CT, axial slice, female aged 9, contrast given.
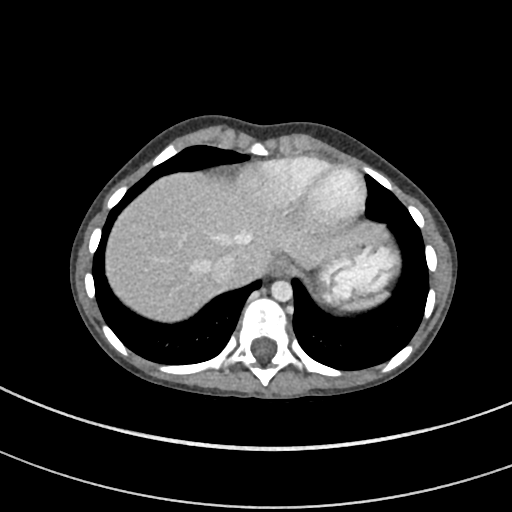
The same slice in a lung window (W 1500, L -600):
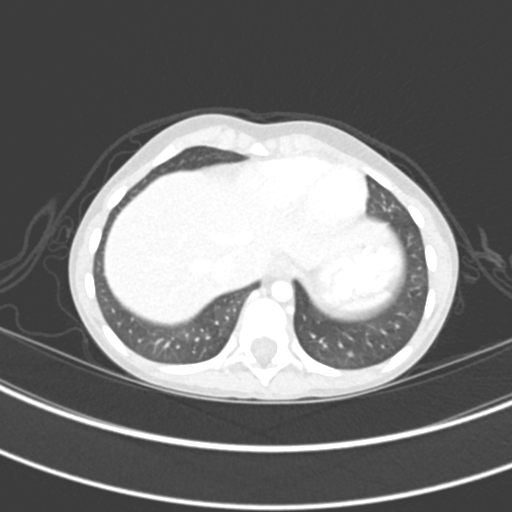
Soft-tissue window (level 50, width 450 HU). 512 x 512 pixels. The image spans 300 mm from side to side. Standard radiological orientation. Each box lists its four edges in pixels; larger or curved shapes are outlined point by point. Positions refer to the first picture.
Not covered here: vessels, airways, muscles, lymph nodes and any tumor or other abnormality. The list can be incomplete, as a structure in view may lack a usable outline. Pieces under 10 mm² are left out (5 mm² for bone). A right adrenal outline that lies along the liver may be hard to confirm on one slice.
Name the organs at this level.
Spinal canal, right lung, left lung, heart, esophagus, liver, spleen and stomach.
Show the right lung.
Outline (191, 146) (231, 150) (245, 158) (233, 163) (167, 173) (135, 196) (116, 216) (107, 235) (103, 252) (107, 283) (115, 297) (130, 311) (152, 322) (168, 325) (188, 320) (221, 294) (257, 281) (260, 284) (247, 296) (235, 327) (216, 355) (196, 363) (159, 363) (127, 347) (108, 325) (96, 299) (92, 267) (110, 211) (153, 168); 31.4 cm².
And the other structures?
Spinal canal: left=250, top=337, right=276, bottom=361
Left lung: outline (367, 176) (390, 191) (417, 225) (427, 266) (427, 296) (417, 329) (394, 355) (361, 369) (336, 369) (312, 358) (298, 342) (292, 323) (292, 283) (294, 279) (298, 280) (318, 307) (336, 317) (360, 316) (390, 298) (402, 273) (402, 253) (387, 225) (366, 214); 35.8 cm²
Heart: outline (292, 155) (338, 160) (363, 176) (363, 209) (346, 228) (336, 233) (315, 233) (295, 227) (261, 210) (234, 182) (237, 171) (247, 162); 26.9 cm²
Esophagus: left=269, top=256, right=290, bottom=277; 1.3 cm²
Liver: outline (176, 173) (225, 176) (255, 208) (309, 234) (336, 235) (360, 222) (369, 222) (385, 227) (390, 239) (347, 246) (308, 268) (300, 266) (286, 253) (276, 254) (267, 262) (263, 275) (216, 293) (187, 317) (176, 321) (154, 319) (131, 308) (114, 291) (105, 270) (106, 245) (114, 224) (128, 205) (157, 180); 72.5 cm²
Spleen: outline (385, 290) (389, 292) (389, 296) (381, 303) (368, 309) (359, 311) (343, 311) (335, 307) (341, 304) (372, 298); 1.7 cm²
Stomach: outline (374, 242) (391, 242) (397, 248) (400, 263) (393, 280) (382, 291) (369, 297) (340, 303) (323, 303) (316, 295) (306, 272) (338, 252); 14.3 cm²
Bones: left=85, top=274, right=94, bottom=297; left=89, top=228, right=100, bottom=252; left=103, top=326, right=126, bottom=354; left=107, top=187, right=125, bottom=207; left=153, top=145, right=176, bottom=165; outline (232, 337) (235, 339) (235, 345) (227, 353) (225, 358) (217, 368) (207, 367) (188, 374) (169, 373) (161, 369) (162, 367) (167, 366) (198, 364) (211, 360) (221, 353); outline (264, 298) (275, 302) (282, 310) (285, 317) (284, 330) (288, 340) (287, 349) (301, 365) (299, 366) (293, 362) (287, 363) (269, 379) (266, 385) (260, 381) (251, 368) (256, 367) (263, 370) (278, 366) (272, 362) (277, 352) (277, 343) (274, 339) (267, 335) (255, 337) (250, 344) (250, 351) (255, 361) (249, 364) (241, 360) (228, 361) (240, 346) (240, 332) (246, 309) (252, 302); left=251, top=144, right=267, bottom=155; outline (294, 340) (311, 359) (324, 366) (327, 366) (338, 371) (339, 375) (330, 376) (309, 371) (292, 347) (292, 343); outline (364, 168) (369, 168) (383, 176) (389, 182) (391, 188) (390, 189) (381, 184); left=383, top=346, right=411, bottom=371; left=408, top=206, right=424, bottom=227; left=425, top=290, right=435, bottom=317; left=426, top=246, right=436, bottom=270
Skin surface: outline (205, 115) (228, 116) (257, 124) (311, 122) (329, 126) (374, 151) (431, 201) (445, 221) (455, 246) (455, 286) (439, 329) (408, 367) (382, 383) (340, 395) (293, 399) (214, 397) (147, 381) (119, 364) (97, 342) (78, 310) (71, 288) (70, 258) (80, 225) (102, 189) (147, 143) (175, 124)